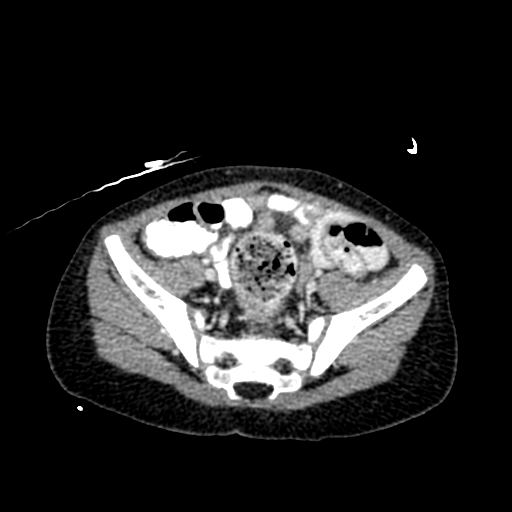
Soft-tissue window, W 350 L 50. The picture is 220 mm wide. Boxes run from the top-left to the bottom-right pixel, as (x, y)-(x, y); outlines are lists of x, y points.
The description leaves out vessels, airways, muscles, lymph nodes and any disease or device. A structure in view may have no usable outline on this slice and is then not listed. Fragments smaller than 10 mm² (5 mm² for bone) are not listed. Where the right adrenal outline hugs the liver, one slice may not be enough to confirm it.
Transverse CT slice, 2-year-old male, contrast-enhanced.
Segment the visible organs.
- Large intestine: outline (184, 199) (192, 199) (200, 221) (208, 228) (219, 232) (216, 240) (208, 243) (204, 251) (195, 256) (175, 259) (158, 259) (150, 256) (144, 251) (140, 243) (141, 229) (153, 217); outline (255, 230) (272, 231) (286, 236) (293, 244) (298, 261) (297, 276) (289, 295) (278, 312) (267, 321) (253, 320) (240, 308) (229, 265) (230, 254) (236, 241)
- Small intestine: outline (262, 190) (288, 194) (317, 206) (360, 216) (383, 238) (389, 253) (386, 265) (376, 273) (369, 271) (363, 280) (352, 278) (336, 267) (317, 268) (303, 287) (303, 297) (299, 297) (295, 289) (300, 271) (299, 255) (310, 246) (310, 242) (297, 243) (288, 233) (288, 228) (296, 220) (274, 211) (273, 229) (251, 228) (234, 238) (227, 255) (231, 288) (223, 289) (208, 254) (209, 246) (219, 238) (220, 229) (203, 222) (196, 210) (196, 201) (246, 196)
- Bones: outline (111, 235) (119, 237) (126, 252) (148, 276) (186, 305) (187, 318) (195, 338) (197, 366) (187, 360) (168, 332) (162, 331) (164, 327) (160, 321) (122, 278) (105, 243) (105, 239); outline (202, 336) (225, 341) (251, 338) (278, 340) (297, 347) (305, 344) (310, 346) (311, 359) (305, 369) (298, 369) (286, 357) (278, 357) (268, 365) (281, 376) (289, 376) (295, 372) (300, 377) (300, 385) (296, 389) (281, 391) (270, 398) (274, 391) (271, 383) (257, 380) (236, 381) (231, 386) (236, 396) (233, 399) (223, 387) (217, 387) (209, 382) (206, 370) (209, 366) (214, 366) (226, 371) (239, 366) (240, 362) (229, 351) (216, 355) (210, 363) (204, 362) (200, 356); (309, 318)-(324, 341); outline (414, 264) (423, 270) (426, 277) (423, 285) (400, 305) (359, 331) (321, 373) (313, 375) (311, 369) (316, 352) (326, 335) (332, 317) (379, 297) (391, 289)
- Skin surface: outline (240, 164) (301, 167) (332, 175) (374, 197) (430, 239) (447, 273) (457, 338) (455, 376) (449, 391) (437, 405) (408, 421) (363, 435) (309, 441) (265, 440) (198, 436) (160, 429) (88, 403) (59, 383) (50, 367) (46, 350) (48, 315) (60, 278) (88, 229) (112, 208) (172, 177) (201, 168)